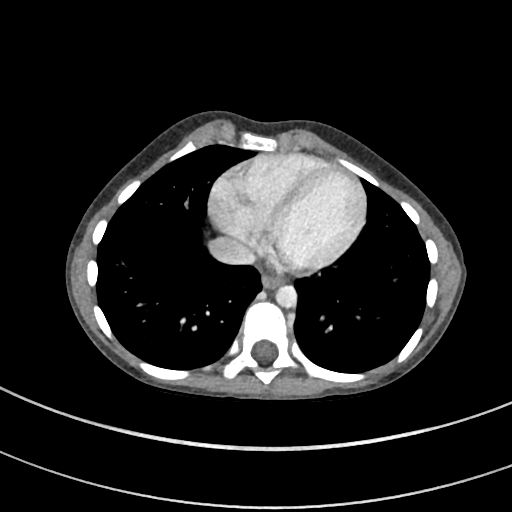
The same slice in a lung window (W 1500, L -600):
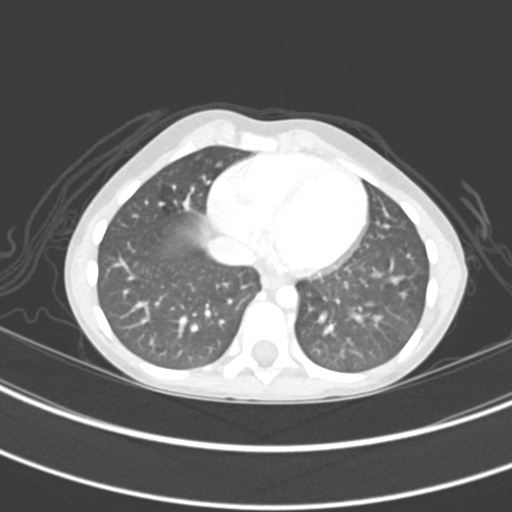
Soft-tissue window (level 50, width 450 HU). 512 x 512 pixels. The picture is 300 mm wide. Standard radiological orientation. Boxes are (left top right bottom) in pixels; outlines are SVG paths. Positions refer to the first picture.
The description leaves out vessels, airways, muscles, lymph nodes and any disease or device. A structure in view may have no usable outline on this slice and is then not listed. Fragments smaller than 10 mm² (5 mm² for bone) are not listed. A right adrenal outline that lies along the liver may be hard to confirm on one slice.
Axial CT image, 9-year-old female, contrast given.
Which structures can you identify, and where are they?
The right lung is at outline M213 145L239 148L251 154L228 167L211 184L201 219L199 241L207 253L222 264L254 268L259 274L261 289L246 307L233 340L219 358L190 369L161 367L131 352L112 331L98 303V245L117 210L146 180L171 162Z. Heart at outline M276 151L306 152L326 158L356 175L365 194V220L353 241L329 264L304 276H288L274 271L246 244L213 227L207 215L208 196L219 176L250 158Z. The spinal canal is at (251 340 277 363). Esophagus: (262 272 286 288). Left lung at outline M364 181L392 198L415 225L425 245L429 279L421 319L399 352L381 365L347 373L316 364L301 349L294 333L298 304L294 285L301 278L320 276L333 267L356 241L367 219Z. The bones are at (87 261 97 285); (92 220 106 243); (94 306 110 336); (118 181 139 203); outline M142 363L167 370L183 371L186 372L187 375L180 379L158 378L146 372L140 365Z; (171 142 195 159); outline M260 302L273 304L283 315L286 326L287 353L295 365L274 367L273 363L278 356V347L268 339H260L252 345L250 350V355L257 365L255 367L244 366L233 377H226L224 374L225 367L243 350L246 314L254 304Z; (230 341 237 353); (243 133 275 151); (256 370 278 384); outline M294 343L297 345L300 352L316 366L333 372L344 374H357L361 375L362 377L358 380L351 382H335L313 376L307 371L302 362L293 354L292 345Z; outline M340 160H344L368 173L377 182V185L347 168L340 162Z; outline M419 329H421V335L418 342L403 360L398 361L401 351L414 333Z; (401 202 419 223); (426 240 438 263); (427 279 437 306). Skin surface at outline M209 111L232 112L264 122L309 120L332 126L396 168L444 216L461 248L465 282L445 331L410 370L378 389L359 395L294 403L207 399L169 393L143 383L113 363L89 338L74 313L66 288L68 249L82 217L116 173L156 137L189 116Z.